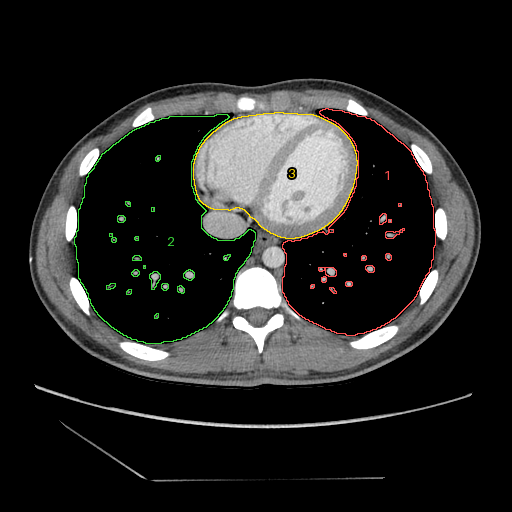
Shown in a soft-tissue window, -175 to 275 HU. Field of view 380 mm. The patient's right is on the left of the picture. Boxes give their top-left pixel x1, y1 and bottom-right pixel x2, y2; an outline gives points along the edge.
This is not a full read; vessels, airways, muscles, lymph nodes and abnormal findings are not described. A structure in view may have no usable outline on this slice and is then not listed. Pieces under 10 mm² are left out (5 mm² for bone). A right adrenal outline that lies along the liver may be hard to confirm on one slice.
Axial CT image, male aged 15, IV and oral contrast given.
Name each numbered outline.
1: left lung
2: right lung
3: heart
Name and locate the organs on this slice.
- Spinal canal: x1=246 y1=307 x2=267 y2=324
- Right lung: outline [216, 114, 229, 117, 203, 138, 191, 162, 191, 185, 195, 198, 206, 210, 201, 216, 201, 227, 218, 240, 233, 240, 251, 229, 255, 232, 251, 252, 235, 274, 227, 304, 206, 327, 181, 339, 161, 343, 131, 339, 97, 314, 78, 278, 74, 237, 86, 177, 102, 153, 136, 128, 169, 116] with a hole [189, 269, 194, 273, 190, 280, 183, 276] with a hole [154, 271, 160, 278, 152, 289, 149, 275]
- Left lung: outline [325, 108, 370, 118, 403, 143, 425, 175, 433, 206, 433, 259, 416, 296, 389, 322, 355, 335, 336, 333, 305, 319, 288, 304, 282, 292, 286, 263, 283, 242, 322, 231, 326, 234, 328, 227, 346, 208, 356, 185, 356, 146, 337, 123, 319, 113] with a hole [383, 213, 386, 220, 380, 224, 379, 217] with a hole [387, 231, 398, 231, 399, 233, 392, 238, 387, 238, 385, 236] with a hole [367, 265, 374, 270, 369, 272, 365, 268] with a hole [326, 267, 332, 267, 336, 274, 327, 275]
- Heart: outline [274, 112, 319, 116, 338, 126, 350, 139, 356, 153, 355, 179, 342, 210, 321, 229, 301, 237, 285, 238, 270, 233, 238, 207, 230, 210, 210, 208, 199, 200, 195, 190, 194, 159, 201, 144, 213, 131, 233, 118]
- Esophagus: x1=256 y1=233 x2=271 y2=247
- Bones: x1=65 y1=207 x2=76 y2=240; outline [72, 278, 78, 281, 85, 293, 88, 301, 88, 313, 86, 313, 79, 306, 71, 292, 70, 281]; outline [94, 149, 97, 149, 98, 151, 98, 156, 96, 160, 86, 173, 80, 174, 79, 170, 82, 160, 89, 152]; x1=121 y1=342 x2=167 y2=360; outline [148, 108, 151, 109, 153, 118, 140, 125, 135, 126, 133, 124, 134, 120]; outline [276, 314, 281, 314, 283, 317, 283, 323, 278, 328, 266, 334, 263, 341, 262, 350, 260, 352, 258, 351, 258, 346, 254, 339, 246, 331, 236, 328, 233, 324, 234, 318, 239, 316, 242, 317, 251, 326, 259, 328, 266, 325, 268, 321]; x1=234 y1=267 x2=281 y2=308; x1=238 y1=98 x2=254 y2=109; outline [349, 100, 352, 100, 361, 106, 366, 113, 363, 115, 348, 110, 347, 106]; outline [389, 326, 396, 327, 396, 332, 389, 339, 382, 343, 374, 347, 365, 349, 358, 349, 352, 346, 352, 342, 357, 341, 372, 332]; outline [412, 145, 415, 145, 421, 149, 429, 158, 432, 168, 431, 172, 427, 172, 422, 168, 412, 151]; outline [434, 270, 437, 272, 438, 276, 436, 284, 427, 299, 423, 303, 421, 303, 420, 290, 426, 278]; x1=435 y1=209 x2=447 y2=239
- Skin surface: outline [300, 78, 344, 82, 390, 102, 428, 129, 463, 172, 479, 212, 479, 249, 469, 280, 444, 321, 416, 347, 377, 369, 342, 381, 307, 386, 234, 388, 155, 381, 115, 369, 73, 341, 41, 301, 29, 264, 30, 235, 38, 205, 54, 171, 69, 150, 124, 106, 163, 88, 199, 82, 262, 86]